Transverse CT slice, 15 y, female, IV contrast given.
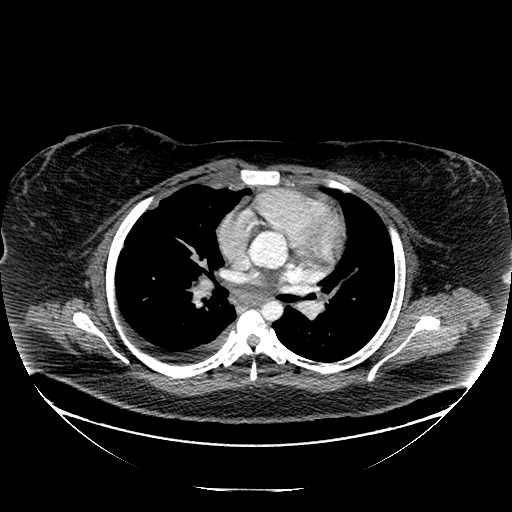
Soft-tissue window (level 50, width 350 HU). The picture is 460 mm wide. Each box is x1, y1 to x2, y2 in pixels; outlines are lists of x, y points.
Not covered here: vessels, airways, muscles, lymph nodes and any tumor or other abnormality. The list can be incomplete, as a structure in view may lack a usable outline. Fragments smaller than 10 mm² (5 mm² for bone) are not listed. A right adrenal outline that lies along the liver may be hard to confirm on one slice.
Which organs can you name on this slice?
Spinal canal, right lung, left lung, heart, right breast and left breast.
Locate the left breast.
Outline [321, 140, 406, 141, 452, 152, 491, 168, 502, 186, 511, 235, 511, 270, 505, 281, 495, 286, 476, 284, 384, 192, 339, 169, 303, 162, 307, 149].
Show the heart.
Outline [277, 187, 319, 190, 338, 203, 344, 217, 345, 246, 330, 272, 309, 287, 267, 290, 246, 283, 230, 270, 219, 249, 216, 231, 223, 218, 249, 194].
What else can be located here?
Spinal canal: x1=244 y1=333 x2=260 y2=345
Right lung: outline [193, 184, 213, 190, 246, 191, 214, 230, 223, 261, 221, 265, 211, 268, 209, 261, 201, 258, 190, 244, 176, 238, 189, 250, 190, 259, 203, 270, 184, 289, 191, 293, 190, 301, 194, 307, 207, 311, 205, 303, 218, 285, 226, 289, 226, 299, 233, 307, 235, 317, 205, 343, 167, 349, 141, 335, 123, 315, 115, 283, 117, 264, 125, 240, 137, 220, 145, 212, 157, 208, 161, 200]
Left lung: outline [331, 191, 359, 198, 378, 215, 392, 246, 394, 281, 386, 314, 374, 334, 353, 353, 341, 359, 321, 361, 289, 349, 279, 339, 273, 324, 283, 316, 287, 307, 313, 322, 327, 310, 327, 304, 341, 286, 360, 269, 357, 265, 330, 290, 324, 289, 322, 282, 336, 269, 349, 242, 349, 228, 341, 201]
Right breast: outline [120, 124, 137, 124, 174, 142, 212, 148, 219, 158, 153, 183, 123, 203, 94, 231, 78, 241, 41, 252, 7, 249, 2, 242, 2, 217, 7, 190, 15, 173, 34, 155, 56, 142, 87, 130]
Skeleton: outline [77, 312, 85, 314, 89, 318, 95, 327, 104, 335, 111, 347, 127, 360, 127, 363, 115, 355, 99, 335, 79, 327, 73, 321, 73, 316]; outline [149, 198, 151, 198, 151, 201, 132, 224, 125, 235, 115, 261, 112, 284, 112, 299, 113, 310, 116, 320, 115, 321, 111, 312, 106, 290, 106, 274, 110, 247, 118, 229, 125, 218, 140, 202]; outline [393, 230, 404, 253, 402, 303, 389, 334, 369, 356, 356, 365, 323, 373, 288, 359, 279, 363, 263, 351, 256, 351, 260, 338, 253, 333, 246, 339, 251, 353, 243, 353, 228, 365, 221, 362, 201, 373, 173, 377, 142, 361, 125, 343, 116, 326, 117, 323, 125, 338, 140, 353, 169, 366, 184, 367, 213, 356, 223, 346, 231, 331, 235, 333, 238, 330, 239, 318, 246, 311, 254, 310, 263, 320, 265, 328, 268, 331, 272, 329, 283, 346, 306, 361, 331, 364, 345, 360, 361, 350, 375, 336, 391, 308, 395, 291]; x1=242 y1=170 x2=279 y2=184; x1=251 y1=363 x2=256 y2=380; x1=329 y1=180 x2=349 y2=190; outline [407, 339, 408, 341, 402, 348, 383, 361, 376, 369, 374, 376, 371, 379, 369, 379, 368, 377, 372, 369]; outline [423, 316, 431, 316, 439, 320, 440, 324, 438, 328, 432, 330, 421, 329, 409, 337, 416, 324]
Outer skin contour: outline [114, 124, 143, 126, 193, 144, 220, 140, 402, 140, 450, 150, 491, 167, 499, 176, 511, 224, 511, 282, 495, 347, 478, 378, 465, 391, 447, 391, 371, 417, 227, 424, 194, 423, 133, 413, 63, 383, 31, 374, 15, 342, 2, 296, 1, 220, 6, 190, 12, 176, 41, 150, 72, 134]; x1=60 y1=409 x2=71 y2=417; x1=430 y1=410 x2=443 y2=419